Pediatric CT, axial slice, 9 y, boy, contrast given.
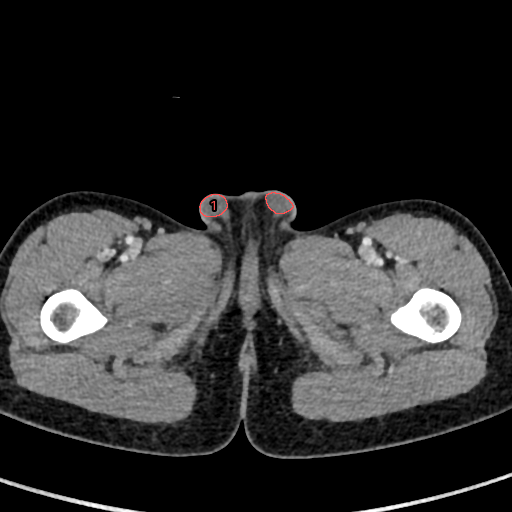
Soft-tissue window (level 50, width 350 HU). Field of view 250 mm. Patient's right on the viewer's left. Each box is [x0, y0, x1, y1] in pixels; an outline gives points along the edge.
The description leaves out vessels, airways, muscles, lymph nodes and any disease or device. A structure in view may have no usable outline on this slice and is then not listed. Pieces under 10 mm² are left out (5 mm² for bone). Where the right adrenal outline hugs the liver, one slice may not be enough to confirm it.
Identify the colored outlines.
1: gonads
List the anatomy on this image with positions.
- Gonads: [199, 194, 227, 216]; [265, 192, 293, 213]; area 2.3 cm²
- Bone: [40, 289, 106, 342]; outline 423,288 444,293 454,302 460,312 461,319 458,328 449,337 441,341 429,342 409,334 397,327 391,320 392,314 407,304 413,295
- Body surface (skin): outline 259,190 285,195 293,204 299,221 308,227 326,224 362,208 398,200 431,200 466,217 510,275 510,412 406,445 312,459 273,457 243,439 236,439 204,455 147,455 69,439 1,417 0,250 1,244 33,210 62,194 101,192 129,198 177,220 191,222 199,213 199,201 210,192 233,194